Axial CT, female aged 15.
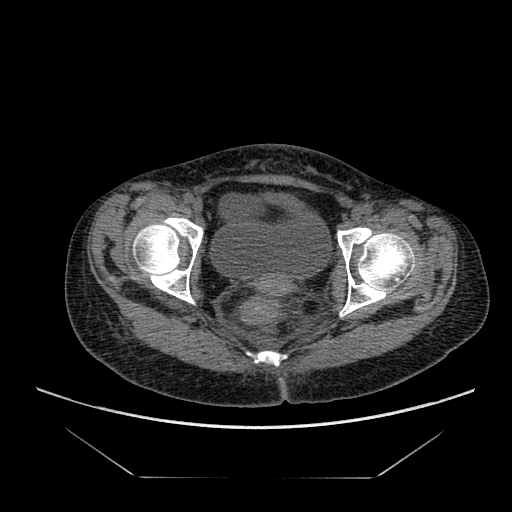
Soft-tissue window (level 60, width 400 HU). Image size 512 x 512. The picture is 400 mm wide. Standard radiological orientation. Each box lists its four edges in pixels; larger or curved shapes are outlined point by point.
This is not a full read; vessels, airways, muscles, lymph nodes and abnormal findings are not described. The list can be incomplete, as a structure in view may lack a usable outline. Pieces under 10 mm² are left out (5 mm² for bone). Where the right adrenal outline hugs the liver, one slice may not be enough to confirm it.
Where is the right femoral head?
At left=133, top=225, right=179, bottom=273.
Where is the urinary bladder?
Outline (311, 211) (324, 222) (331, 244) (328, 260) (313, 275) (228, 277) (215, 269) (210, 249) (221, 227) (238, 222) (280, 225).
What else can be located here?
- Rectum: left=236, top=295, right=283, bottom=325
- Uterus and cervix: left=253, top=276, right=294, bottom=294
- Left femoral head: left=358, top=234, right=414, bottom=290
- Other bones: outline (168, 218) (184, 218) (201, 228) (202, 231) (201, 240) (189, 271) (189, 293) (193, 301) (191, 303) (160, 289) (154, 285) (150, 278) (153, 274) (163, 274) (170, 272) (175, 268) (184, 271) (190, 266) (193, 260) (191, 243) (165, 223); left=255, top=352, right=283, bottom=365; outline (353, 228) (367, 228) (371, 231) (372, 235) (363, 244) (354, 243) (351, 246) (351, 252) (347, 267) (342, 249) (338, 242) (338, 232) (341, 230) (349, 230); outline (348, 272) (356, 285) (365, 282) (373, 288) (383, 291) (385, 293) (384, 297) (377, 301) (359, 307) (349, 313) (342, 314) (341, 312) (348, 299)
- Skin surface: outline (252, 144) (288, 144) (322, 152) (461, 221) (479, 250) (489, 291) (487, 314) (476, 333) (440, 362) (388, 389) (327, 403) (292, 402) (271, 407) (216, 407) (167, 397) (126, 381) (90, 354) (74, 332) (64, 293) (70, 240) (84, 212) (104, 194) (135, 176)